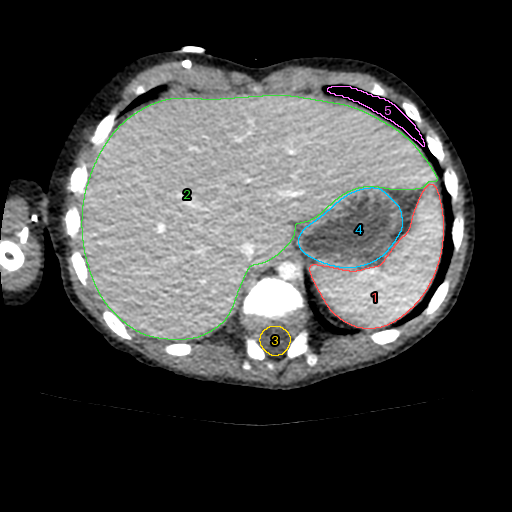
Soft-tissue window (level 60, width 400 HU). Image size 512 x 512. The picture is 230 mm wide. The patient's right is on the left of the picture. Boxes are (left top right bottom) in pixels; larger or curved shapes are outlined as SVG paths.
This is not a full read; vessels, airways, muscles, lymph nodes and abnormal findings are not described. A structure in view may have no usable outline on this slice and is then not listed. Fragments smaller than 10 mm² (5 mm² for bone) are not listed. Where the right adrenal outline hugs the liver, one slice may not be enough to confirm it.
Axial CT, 5 y, boy, IV contrast given.
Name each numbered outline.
1: spleen
2: liver
3: spinal canal
4: stomach
5: left lung
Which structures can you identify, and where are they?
Liver at outline M262 95L298 96L362 110L407 137L427 160L437 180L415 189L359 187L340 196L316 217L297 223L294 235L284 249L271 259L249 267L229 314L211 331L186 339L158 338L136 331L104 302L84 253L82 205L86 185L100 151L120 124L155 102L170 98L219 99Z. Right lung: (134 92 153 104). The spinal canal is at outline M269 326H280L285 329L290 336L289 345L282 354L271 355L266 352L260 345V334L264 329Z. Stomach at outline M370 187L384 191L401 211V231L382 256L364 265L339 267L318 261L300 249L298 237L306 226L347 194Z. Spleen at outline M428 184H433L439 194L443 240L439 261L427 289L412 308L387 325L362 328L343 321L322 298L311 277L310 265L350 271L379 265L408 230L418 199Z. Left lung: outline M331 86H350L373 96H378L388 100L394 104L415 125L423 139L424 146L412 138L401 127L379 113L357 101H353L341 95L330 93L327 91V88Z. Skeleton at outline M4 240L13 242L18 245L24 255V261L21 266L12 271L7 270L1 265L0 248L1 242Z; (65 208 80 237); (69 165 87 193); (71 252 87 284); (92 114 114 145); (103 311 130 339); (166 343 190 356); outline M264 278H276L281 280L284 278H290L285 281L291 284L298 291L302 299V305L275 318L245 313L243 310L245 298L250 289Z; (247 340 264 359); (287 333 307 357); (308 355 316 364); (371 84 383 94); (371 329 399 344); (403 103 420 121); (426 281 448 314); (427 136 444 160); (444 171 457 199); (452 217 463 249). Outer skin contour: outline M190 48L252 66L306 57L358 60L391 73L425 104L447 135L465 170L473 199L474 238L469 264L455 301L422 338L397 355L373 365L302 387L266 389L186 377L128 355L90 324L52 273L25 301L13 302L1 296V207L12 188L22 181L38 180L49 173L83 107L118 71L145 56L166 51L178 53Z.